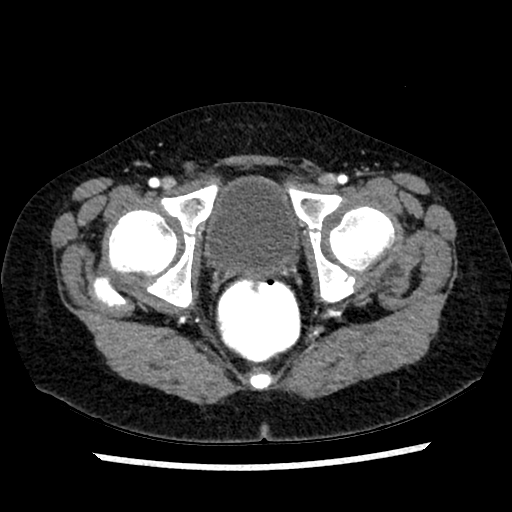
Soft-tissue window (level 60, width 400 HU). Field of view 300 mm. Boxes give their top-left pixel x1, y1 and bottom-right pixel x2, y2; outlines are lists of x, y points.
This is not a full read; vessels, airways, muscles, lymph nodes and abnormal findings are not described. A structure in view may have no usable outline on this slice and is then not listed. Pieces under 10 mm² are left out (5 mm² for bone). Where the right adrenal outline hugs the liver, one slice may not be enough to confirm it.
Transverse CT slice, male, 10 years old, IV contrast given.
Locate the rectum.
Outline [254, 273, 270, 274, 283, 280, 294, 293, 301, 316, 297, 342, 277, 359, 262, 364, 248, 362, 231, 353, 219, 339, 214, 326, 216, 300, 222, 289, 233, 279].
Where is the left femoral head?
Outline [363, 206, 371, 206, 379, 210, 390, 220, 394, 229, 394, 240, 391, 247, 373, 265, 361, 271, 346, 266, 335, 256, 330, 246, 329, 233, 348, 212].
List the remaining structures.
Urinary bladder: outline [243, 175, 269, 178, 282, 188, 289, 200, 299, 249, 287, 267, 272, 270, 221, 269, 204, 258, 204, 245, 217, 197, 228, 181]
Right femoral head: outline [98, 276, 107, 276, 109, 278, 109, 285, 125, 300, 125, 303, 112, 306, 100, 300, 93, 288, 93, 281]; outline [132, 210, 147, 210, 160, 215, 176, 236, 176, 248, 172, 259, 161, 271, 153, 275, 117, 272, 110, 264, 108, 249, 110, 234, 119, 218]
Other bones: outline [211, 185, 217, 188, 211, 211, 195, 227, 196, 236, 190, 272, 191, 301, 185, 307, 177, 306, 147, 289, 172, 268, 185, 251, 182, 225, 177, 217, 171, 215, 164, 208, 161, 201, 163, 198, 185, 195]; x1=250 y1=374 x2=270 y2=388; outline [291, 188, 317, 194, 334, 194, 341, 198, 338, 206, 323, 218, 320, 234, 322, 255, 354, 279, 353, 291, 337, 301, 325, 300, 320, 294, 319, 278, 309, 227, 295, 212, 289, 192]
Skin surface: outline [226, 102, 270, 102, 318, 112, 434, 164, 459, 179, 482, 201, 510, 251, 510, 298, 489, 358, 480, 375, 465, 391, 413, 419, 353, 437, 311, 443, 185, 445, 114, 429, 72, 410, 38, 387, 22, 358, 1, 298, 1, 256, 21, 211, 52, 179, 140, 130, 192, 108]